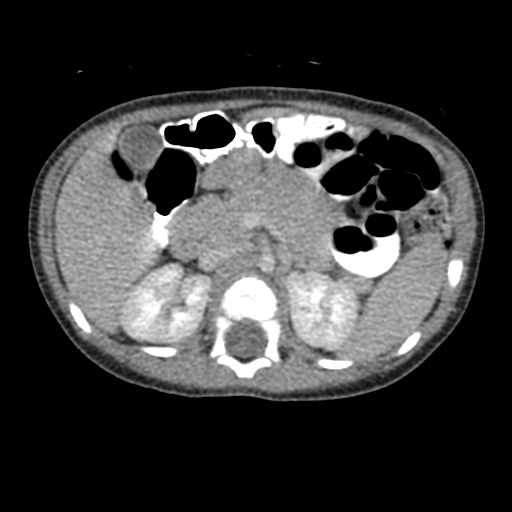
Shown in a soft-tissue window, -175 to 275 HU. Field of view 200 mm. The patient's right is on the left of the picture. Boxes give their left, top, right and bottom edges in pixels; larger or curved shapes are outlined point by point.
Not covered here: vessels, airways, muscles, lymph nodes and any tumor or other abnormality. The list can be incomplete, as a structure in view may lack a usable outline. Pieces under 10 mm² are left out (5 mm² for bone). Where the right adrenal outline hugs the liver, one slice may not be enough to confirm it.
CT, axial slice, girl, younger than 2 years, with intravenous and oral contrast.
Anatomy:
- Liver: outline (111, 132) (117, 132) (117, 136) (108, 152) (108, 167) (140, 201) (152, 240) (159, 248) (158, 256) (126, 292) (115, 332) (95, 325) (74, 299) (60, 267) (55, 237) (57, 206) (66, 178) (82, 154); left=244, top=108, right=296, bottom=119
- Large intestine: outline (209, 110) (218, 110) (237, 123) (257, 118) (318, 114) (365, 126) (368, 132) (359, 139) (341, 130) (319, 140) (302, 139) (293, 146) (290, 162) (278, 157) (268, 160) (245, 146) (203, 165) (198, 172) (196, 193) (173, 216) (166, 231) (167, 244) (161, 247) (152, 233) (148, 208) (137, 190) (114, 173) (110, 155) (116, 148) (129, 167) (137, 172) (146, 172) (164, 149) (162, 125); left=403, top=193, right=452, bottom=249
- Gallbladder: left=119, top=123, right=162, bottom=169
- Right kidney: outline (174, 262) (181, 265) (184, 276) (202, 273) (211, 280) (199, 325) (187, 337) (168, 343) (153, 343) (131, 337) (124, 330) (121, 319) (126, 298) (145, 276)
- Duodenum: outline (212, 194) (219, 195) (220, 204) (199, 220) (197, 254) (194, 257) (185, 260) (176, 257) (170, 250) (168, 244) (168, 233) (172, 222) (185, 208)
- Pancreas: outline (236, 197) (265, 202) (291, 214) (316, 239) (322, 248) (322, 255) (314, 257) (300, 252) (268, 216) (253, 210) (247, 211) (243, 215) (242, 225) (246, 233) (241, 245) (203, 249) (200, 241) (201, 221); left=340, top=275, right=373, bottom=293
- Small intestine: outline (373, 128) (405, 135) (426, 146) (437, 158) (443, 176) (443, 186) (425, 194) (401, 218) (399, 254) (392, 266) (380, 275) (367, 276) (339, 266) (318, 271) (308, 262) (322, 258) (324, 246) (292, 211) (260, 197) (202, 186) (202, 170) (238, 150) (248, 148) (262, 160) (277, 160) (291, 165) (295, 162) (294, 149) (300, 142) (321, 142) (339, 132) (360, 141) (368, 137)
- Spinal canal: left=228, top=322, right=263, bottom=354
- Left kidney: outline (293, 272) (324, 274) (333, 280) (347, 282) (353, 289) (357, 299) (357, 317) (350, 334) (338, 347) (329, 349) (311, 345) (295, 331) (290, 317) (286, 285) (288, 275)
- Left adrenal gland: left=293, top=263, right=307, bottom=268
- Spleen: outline (427, 241) (437, 241) (444, 246) (445, 268) (438, 293) (422, 320) (403, 339) (377, 355) (361, 359) (338, 356) (338, 350) (351, 337) (375, 286) (410, 251)
- Bones: left=70, top=304, right=90, bottom=332; left=143, top=347, right=176, bottom=356; outline (243, 277) (255, 277) (271, 290) (276, 300) (276, 310) (271, 319) (279, 325) (276, 344) (278, 360) (271, 359) (270, 365) (258, 368) (251, 377) (240, 377) (229, 366) (218, 363) (217, 355) (211, 355) (219, 329) (216, 324) (217, 319) (223, 317) (230, 322) (222, 335) (225, 353) (228, 356) (241, 364) (248, 364) (266, 357) (265, 350) (269, 340) (267, 332) (260, 322) (245, 316) (239, 319) (228, 317) (222, 307) (226, 291); left=318, top=359, right=351, bottom=369; left=398, top=332, right=419, bottom=354; left=447, top=260, right=462, bottom=286
- Skin surface: outline (247, 85) (324, 89) (399, 106) (424, 118) (442, 132) (463, 154) (475, 174) (484, 209) (484, 238) (479, 269) (467, 307) (450, 334) (421, 364) (385, 387) (345, 398) (314, 401) (191, 397) (149, 389) (112, 375) (84, 355) (63, 331) (42, 295) (30, 256) (28, 214) (36, 178) (56, 146) (86, 119) (120, 102) (160, 93)